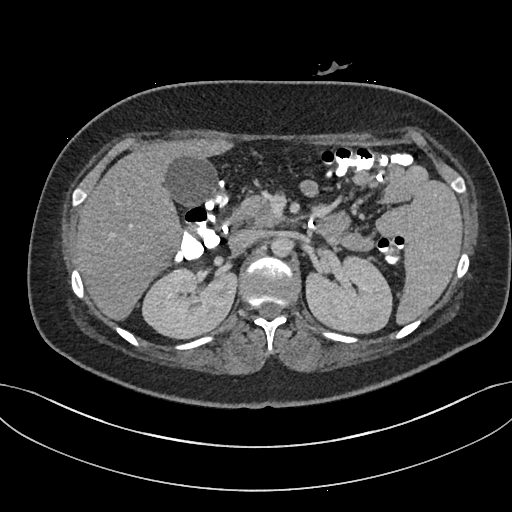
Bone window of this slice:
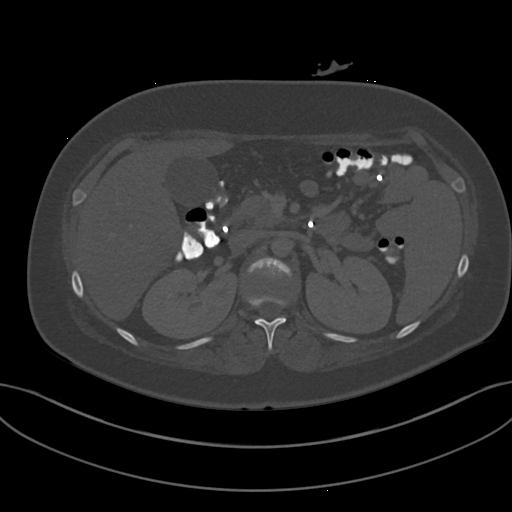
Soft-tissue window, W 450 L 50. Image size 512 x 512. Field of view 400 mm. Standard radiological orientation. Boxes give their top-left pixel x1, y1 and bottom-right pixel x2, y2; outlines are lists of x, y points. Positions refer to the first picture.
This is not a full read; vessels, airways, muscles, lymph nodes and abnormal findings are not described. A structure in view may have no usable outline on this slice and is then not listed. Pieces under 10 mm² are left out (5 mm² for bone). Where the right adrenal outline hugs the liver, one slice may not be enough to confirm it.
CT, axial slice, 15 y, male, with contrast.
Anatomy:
Spinal canal at x1=259 y1=303 x2=280 y2=318. The liver is at outline [186, 139, 225, 140, 232, 146, 210, 156, 180, 154, 168, 160, 163, 169, 162, 184, 179, 222, 177, 252, 147, 285, 128, 316, 122, 320, 111, 319, 96, 305, 81, 274, 77, 229, 82, 209, 101, 180, 122, 158, 151, 144]. Gallbladder at x1=164 y1=155 x2=216 y2=205. The spleen is at outline [433, 179, 446, 184, 457, 199, 462, 228, 459, 253, 449, 281, 437, 298, 417, 317, 399, 324, 396, 317, 406, 285, 404, 251, 410, 209, 419, 188]. Pancreas at x1=230 y1=195 x2=274 y2=229. Duodenum: x1=217 y1=218 x2=239 y2=238. The small intestine is at x1=299 y1=180 x2=318 y2=197; outline [339, 210, 344, 210, 351, 220, 348, 227, 349, 231, 353, 233, 358, 232, 363, 237, 373, 240, 374, 244, 371, 250, 351, 250, 340, 243, 336, 246, 332, 246, 321, 234, 313, 232, 308, 228, 307, 220, 309, 218, 329, 215]; outline [393, 163, 406, 171, 413, 165, 419, 165, 426, 170, 428, 177, 417, 188, 411, 200, 406, 236, 394, 234, 388, 238, 378, 230, 375, 222, 385, 212, 406, 202, 378, 203, 381, 192, 387, 184, 382, 183, 375, 187, 356, 185, 353, 182, 353, 176, 360, 171, 369, 173, 381, 171]. Large intestine at outline [219, 176, 226, 185, 229, 198, 227, 206, 215, 225, 214, 230, 220, 240, 212, 248, 204, 249, 198, 258, 185, 260, 177, 264, 174, 260, 182, 240, 184, 214, 188, 209, 204, 203, 211, 197, 216, 188]; x1=320 y1=147 x2=413 y2=178; x1=376 y1=235 x2=405 y2=264. The right kidney is at outline [184, 268, 195, 276, 195, 290, 199, 294, 214, 279, 229, 272, 236, 276, 236, 287, 231, 306, 218, 325, 194, 337, 177, 338, 160, 333, 149, 325, 143, 317, 142, 308, 146, 294, 154, 284, 171, 272]. Left kidney at outline [349, 256, 356, 256, 371, 263, 389, 288, 389, 317, 385, 325, 377, 331, 354, 333, 335, 329, 317, 319, 308, 305, 306, 280, 311, 272, 351, 294, 357, 293, 356, 286, 342, 266, 343, 261]. The bones are at x1=71 y1=271 x2=83 y2=297; x1=73 y1=190 x2=85 y2=205; x1=116 y1=328 x2=137 y2=345; outline [204, 337, 209, 337, 211, 339, 195, 347, 187, 349, 179, 349, 177, 347, 184, 344, 188, 344]; outline [265, 257, 279, 260, 290, 269, 291, 274, 288, 275, 282, 272, 279, 275, 276, 270, 275, 274, 270, 274, 267, 272, 268, 270, 265, 267, 255, 269, 251, 272, 248, 271, 251, 264]; x1=249 y1=296 x2=283 y2=305; outline [282, 316, 286, 320, 275, 328, 271, 349, 269, 349, 266, 331, 262, 326, 255, 323, 254, 320, 258, 318, 263, 318, 266, 321, 270, 322, 277, 317]; outline [325, 333, 335, 333, 342, 336, 354, 338, 355, 341, 345, 342, 335, 340, 326, 336, 324, 334]; outline [417, 321, 419, 321, 419, 323, 413, 330, 401, 337, 396, 337, 397, 334, 405, 326]; x1=452 y1=178 x2=464 y2=191; x1=457 y1=254 x2=468 y2=277. Skin surface: outline [321, 76, 387, 86, 418, 96, 457, 122, 486, 157, 510, 215, 511, 285, 503, 314, 484, 339, 427, 369, 373, 391, 315, 405, 259, 409, 203, 407, 147, 395, 79, 367, 46, 342, 34, 322, 28, 298, 30, 237, 48, 175, 66, 144, 82, 127, 117, 102, 159, 86, 210, 80, 309, 80].